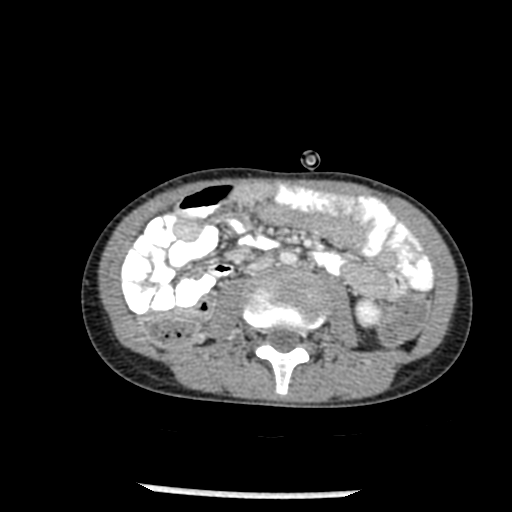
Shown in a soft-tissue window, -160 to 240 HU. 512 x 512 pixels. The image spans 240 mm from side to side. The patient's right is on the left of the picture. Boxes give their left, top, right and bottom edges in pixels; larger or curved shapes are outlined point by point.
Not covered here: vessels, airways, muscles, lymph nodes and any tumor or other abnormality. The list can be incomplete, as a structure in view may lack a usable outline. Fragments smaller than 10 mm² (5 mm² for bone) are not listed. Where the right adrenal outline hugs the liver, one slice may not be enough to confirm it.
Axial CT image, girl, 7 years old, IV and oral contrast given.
Structures:
| Structure | Location |
|---|---|
| Small intestine | outline (244, 183) (291, 183) (335, 194) (381, 200) (421, 246) (431, 266) (431, 287) (405, 289) (381, 301) (360, 296) (339, 275) (322, 268) (311, 258) (309, 251) (324, 240) (322, 237) (274, 227) (273, 230) (289, 243) (268, 253) (239, 248) (233, 238) (216, 243) (215, 258) (237, 268) (218, 283) (211, 308) (202, 318) (162, 310) (132, 311) (123, 293) (123, 267) (147, 223) (190, 192) (209, 186); about 54.3 cm² on this slice |
| Large intestine | outline (152, 313) (168, 314) (185, 318) (198, 322) (200, 325) (196, 335) (188, 344) (176, 348) (165, 348) (151, 341) (140, 327) (140, 319); outline (405, 292) (410, 292) (412, 294) (428, 293) (431, 296) (431, 307) (425, 323) (411, 338) (405, 341) (384, 337) (380, 332) (380, 325) (386, 305); about 7.8 cm² on this slice |
| Left kidney | outline (363, 298) (373, 300) (379, 304) (383, 309) (383, 316) (378, 322) (365, 326) (359, 321) (356, 315) (356, 307) (358, 302); about 1.3 cm² on this slice |
| Skeleton | outline (263, 293) (267, 294) (270, 297) (274, 306) (284, 308) (289, 307) (295, 309) (301, 316) (303, 323) (306, 326) (313, 324) (319, 318) (322, 318) (323, 320) (318, 326) (312, 328) (284, 322) (272, 324) (267, 327) (255, 327) (244, 318) (244, 311) (249, 307) (250, 311) (253, 312) (256, 309) (255, 296) (261, 295); outline (263, 345) (269, 345) (280, 353) (287, 353) (297, 347) (301, 347) (306, 351) (308, 355) (309, 358) (307, 361) (296, 364) (292, 369) (287, 384) (287, 392) (284, 394) (278, 393) (276, 391) (276, 377) (271, 362) (267, 359) (259, 357) (256, 354) (256, 350) |
| Outer skin contour | outline (224, 168) (308, 170) (313, 173) (331, 169) (387, 184) (427, 208) (455, 242) (471, 285) (469, 331) (460, 353) (449, 368) (429, 384) (401, 397) (368, 405) (334, 408) (278, 407) (175, 397) (136, 385) (114, 371) (90, 340) (82, 313) (82, 279) (92, 248) (114, 216) (140, 195) (185, 174) |